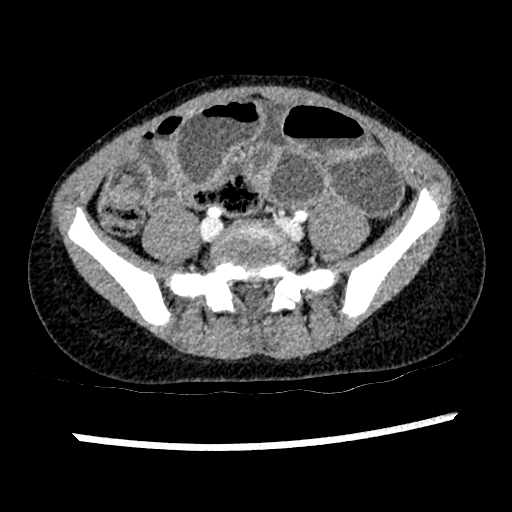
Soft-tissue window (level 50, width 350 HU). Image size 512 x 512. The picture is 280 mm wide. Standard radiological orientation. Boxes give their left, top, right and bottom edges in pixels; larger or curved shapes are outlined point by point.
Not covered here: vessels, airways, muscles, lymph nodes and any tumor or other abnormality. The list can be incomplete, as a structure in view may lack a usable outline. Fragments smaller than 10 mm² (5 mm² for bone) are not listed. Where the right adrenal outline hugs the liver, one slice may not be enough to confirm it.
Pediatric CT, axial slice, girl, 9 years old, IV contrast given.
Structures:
Small intestine at outline (233, 98) (251, 98) (260, 104) (262, 125) (257, 139) (271, 145) (287, 142) (281, 122) (295, 103) (314, 102) (350, 115) (368, 130) (401, 172) (405, 187) (401, 203) (393, 212) (380, 217) (366, 215) (334, 195) (304, 207) (289, 208) (267, 200) (263, 190) (245, 172) (233, 173) (214, 185) (197, 188) (187, 207) (169, 207) (157, 214) (151, 214) (137, 204) (120, 207) (98, 199) (109, 170) (135, 150) (139, 135) (157, 120) (175, 112); 70.8 cm². Large intestine at left=96, top=204, right=146, bottom=236; left=192, top=173, right=262, bottom=217; 10.0 cm². The urinary bladder is at left=258, top=101, right=289, bottom=144; 2.6 cm². Bones: outline (78, 209) (82, 211) (94, 233) (107, 247) (127, 262) (154, 277) (165, 308) (169, 313) (163, 324) (156, 325) (148, 322) (116, 279) (89, 252) (70, 238) (69, 230); outline (225, 263) (244, 269) (252, 267) (260, 269) (278, 264) (299, 276) (316, 270) (328, 270) (333, 275) (333, 281) (322, 289) (302, 289) (299, 299) (292, 308) (283, 307) (276, 310) (272, 308) (272, 302) (276, 285) (281, 279) (279, 276) (229, 280) (227, 285) (232, 303) (230, 310) (215, 311) (208, 305) (202, 294) (180, 295) (170, 286) (175, 274) (203, 276); outline (423, 190) (426, 190) (435, 202) (439, 211) (438, 219) (415, 239) (391, 267) (365, 310) (355, 316) (348, 315) (343, 308) (348, 280) (352, 271) (386, 248) (401, 233). Skin surface at outline (223, 74) (302, 75) (342, 84) (374, 102) (444, 159) (473, 210) (485, 256) (483, 284) (473, 313) (446, 348) (420, 363) (376, 373) (297, 381) (144, 386) (101, 377) (77, 364) (55, 344) (36, 312) (28, 282) (32, 238) (53, 186) (84, 150) (141, 107) (183, 84).